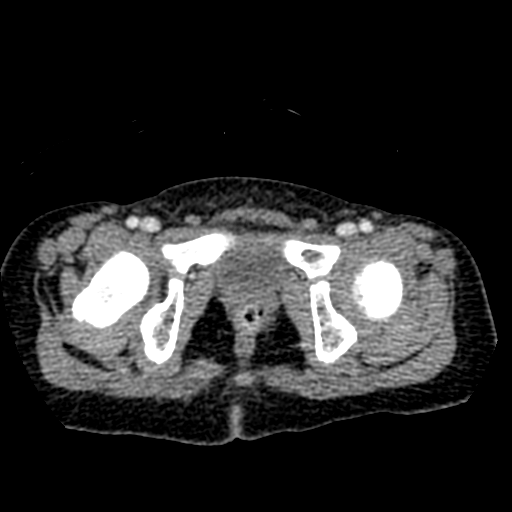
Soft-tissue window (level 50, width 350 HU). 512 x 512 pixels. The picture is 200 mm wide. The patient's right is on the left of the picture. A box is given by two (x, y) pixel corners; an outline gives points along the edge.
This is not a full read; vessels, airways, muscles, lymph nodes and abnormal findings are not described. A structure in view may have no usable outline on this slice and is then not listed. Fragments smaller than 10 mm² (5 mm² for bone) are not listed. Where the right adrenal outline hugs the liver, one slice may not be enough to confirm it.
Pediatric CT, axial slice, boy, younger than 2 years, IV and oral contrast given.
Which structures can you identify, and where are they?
- Urinary bladder: outline (250, 235) (275, 235) (282, 238) (280, 248) (289, 265) (291, 278) (280, 290) (247, 301) (228, 311) (214, 278) (213, 266) (234, 239)
- Rectum: (234, 304)-(268, 331)
- Right proximal femur: outline (120, 250) (131, 252) (142, 261) (149, 272) (149, 286) (138, 304) (121, 315) (112, 325) (96, 329) (84, 321) (75, 319) (71, 304) (108, 259)
- Left proximal femur: (351, 259)-(402, 320)
- Other bones: outline (172, 278) (182, 282) (183, 307) (179, 317) (177, 336) (171, 355) (161, 363) (157, 363) (146, 355) (140, 325) (145, 314) (156, 304) (160, 304) (166, 299) (169, 291) (169, 282); outline (213, 233) (221, 234) (229, 240) (228, 244) (219, 256) (210, 263) (192, 263) (186, 271) (182, 273) (176, 269) (170, 259) (164, 256) (162, 248) (167, 244) (182, 244); (284, 240)-(340, 278); outline (319, 281) (328, 283) (331, 306) (353, 326) (356, 332) (356, 340) (332, 362) (325, 362) (318, 359) (315, 349) (314, 322) (310, 305) (310, 287)
- Outer skin contour: outline (218, 176) (300, 181) (353, 201) (430, 220) (453, 233) (466, 246) (477, 265) (494, 323) (491, 353) (468, 395) (452, 406) (430, 412) (369, 415) (304, 431) (216, 445) (92, 433) (71, 427) (60, 419) (34, 383) (1, 306) (5, 302) (1, 254) (30, 222) (51, 210) (91, 201) (135, 200) (183, 182)